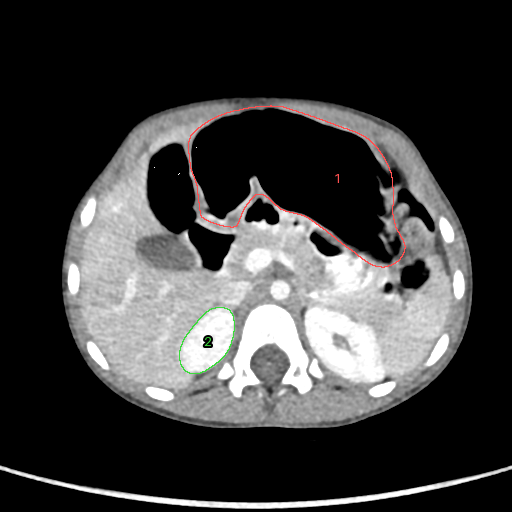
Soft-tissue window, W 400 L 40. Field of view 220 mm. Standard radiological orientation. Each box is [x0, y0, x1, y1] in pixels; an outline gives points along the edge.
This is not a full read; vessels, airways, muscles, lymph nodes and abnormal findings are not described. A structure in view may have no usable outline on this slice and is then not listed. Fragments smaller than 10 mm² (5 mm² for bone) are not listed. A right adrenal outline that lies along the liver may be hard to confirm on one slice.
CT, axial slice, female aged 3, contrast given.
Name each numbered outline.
1: stomach
2: right kidney
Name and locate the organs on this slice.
Spinal canal: outline 264,345 275,345 280,347 285,351 289,358 289,366 285,374 278,381 262,381 255,375 252,370 252,355 259,347
Liver: outline 190,122 201,122 184,140 161,143 147,156 143,177 144,199 147,210 161,229 141,233 131,245 133,259 149,272 173,277 199,272 208,278 224,279 213,302 190,324 177,346 179,367 184,373 195,376 187,387 181,389 133,381 111,366 96,342 83,310 80,264 86,234 108,189 159,133 171,126; 31.7 cm²
Gallbladder: outline 152,233 170,233 181,236 187,240 197,259 196,269 185,274 167,274 148,269 141,265 134,254 135,243 141,237; 4.0 cm²
Spleen: outline 445,275 449,278 451,306 436,340 414,369 397,378 389,377 385,370 382,336 414,300; 7.4 cm²
Stomach: outline 270,105 283,106 355,131 378,148 391,172 392,213 405,245 398,261 384,267 372,265 307,217 280,209 262,194 256,194 249,201 236,226 219,225 201,217 197,186 189,162 190,135 218,115; 40.3 cm²
Pancreas: outline 257,229 281,232 305,244 314,253 321,265 323,283 308,289 302,287 299,283 296,269 285,253 279,248 270,246 256,247 246,256 244,266 251,272 251,277 234,276 229,266 234,249 243,235; outline 355,298 378,300 389,305 391,309 391,316 380,335 377,334 372,325 365,319 335,307 344,301; 6.8 cm²
Duodenum: outline 197,219 201,219 209,224 222,228 237,228 239,230 239,236 231,250 224,273 220,277 207,275 200,270 197,252 186,236 186,232; 3.6 cm²
Small intestine: outline 256,196 264,197 283,212 305,218 374,268 389,268 397,264 395,290 404,306 403,310 392,317 393,308 387,301 361,296 333,305 311,302 307,292 326,282 324,265 316,251 302,239 285,231 266,227 243,232 240,229 244,211; 10.7 cm²
Large intestine: outline 173,141 184,142 186,145 187,164 194,183 198,210 196,218 182,234 167,231 160,225 148,208 145,191 149,156 158,147; outline 392,171 403,186 424,204 435,220 437,228 435,246 445,268 445,272 439,278 406,305 396,287 400,261 406,253 406,242 394,216; 14.3 cm²
Right kidney: outline 215,307 227,308 233,315 234,331 231,344 225,355 214,365 200,373 189,373 180,364 180,346 184,337 197,320 206,311; 4.9 cm²
Left kidney: outline 316,305 334,309 349,316 352,321 364,322 373,329 384,370 384,378 381,381 361,383 344,379 319,360 307,340 304,329 304,313 309,307; 8.1 cm²
Bones: [68, 267, 79, 291]; [81, 201, 95, 223]; [88, 344, 105, 365]; [148, 388, 170, 400]; outline 266,304 276,305 288,313 306,356 319,368 319,374 310,379 306,391 300,391 284,380 289,359 286,353 273,343 260,346 252,354 250,367 256,381 246,386 240,393 235,394 230,387 230,381 220,374 223,367 230,364 236,356 250,313; [372, 383, 392, 395]; [429, 337, 447, 362]; [440, 220, 453, 240]; [454, 273, 463, 296]
Skin surface: outline 216,98 289,98 340,104 392,124 415,145 459,219 469,248 473,278 469,317 459,346 443,370 420,391 386,411 339,427 226,429 190,425 143,409 115,393 88,366 72,336 62,297 62,258 74,211 118,145 141,120 167,108